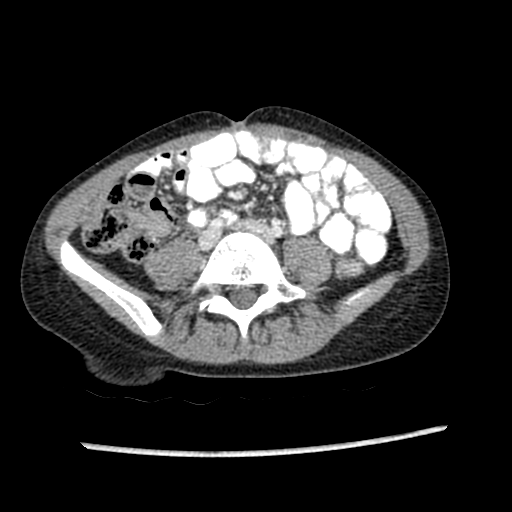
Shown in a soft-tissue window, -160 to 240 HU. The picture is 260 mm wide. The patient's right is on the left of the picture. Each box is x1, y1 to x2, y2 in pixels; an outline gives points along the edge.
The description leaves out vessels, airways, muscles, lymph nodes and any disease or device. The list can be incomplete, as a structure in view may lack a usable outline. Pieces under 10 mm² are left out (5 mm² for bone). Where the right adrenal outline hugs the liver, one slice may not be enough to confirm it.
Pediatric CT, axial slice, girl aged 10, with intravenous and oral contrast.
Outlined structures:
The large intestine is at outline [137, 171, 154, 176, 155, 193, 164, 196, 179, 217, 179, 225, 173, 236, 138, 264, 125, 259, 119, 249, 106, 253, 90, 251, 82, 241, 80, 229, 102, 194, 116, 182]; x1=334 y1=252 x2=364 y2=278. Small intestine at outline [234, 130, 313, 144, 353, 164, 382, 195, 391, 213, 391, 226, 384, 234, 387, 248, 382, 258, 368, 264, 358, 254, 354, 242, 349, 250, 338, 253, 321, 241, 318, 226, 304, 235, 292, 235, 287, 225, 283, 193, 288, 182, 299, 180, 301, 174, 277, 176, 273, 163, 257, 164, 239, 155, 240, 160, 255, 170, 255, 181, 223, 187, 220, 193, 203, 203, 173, 190, 174, 168, 164, 167, 158, 176, 147, 170, 131, 171, 161, 152, 184, 148]; x1=182 y1=208 x2=210 y2=232; x1=216 y1=208 x2=239 y2=225. The skeleton is at outline [65, 242, 100, 275, 140, 298, 161, 326, 158, 332, 152, 335, 146, 334, 131, 316, 104, 291, 65, 268, 61, 259, 61, 247]; outline [236, 232, 253, 234, 266, 244, 285, 279, 305, 292, 303, 297, 279, 301, 264, 308, 250, 320, 244, 335, 237, 322, 228, 315, 210, 311, 206, 306, 202, 309, 200, 304, 220, 296, 235, 308, 245, 310, 268, 290, 264, 283, 202, 282, 195, 287, 216, 247]. Outer skin contour: outline [271, 106, 300, 110, 338, 126, 394, 163, 423, 190, 439, 218, 449, 262, 449, 293, 439, 321, 420, 343, 404, 353, 341, 371, 286, 378, 210, 378, 175, 374, 142, 386, 118, 386, 97, 379, 68, 344, 31, 316, 24, 303, 20, 282, 22, 260, 28, 238, 43, 207, 76, 175, 130, 140, 166, 122, 195, 112, 240, 117].